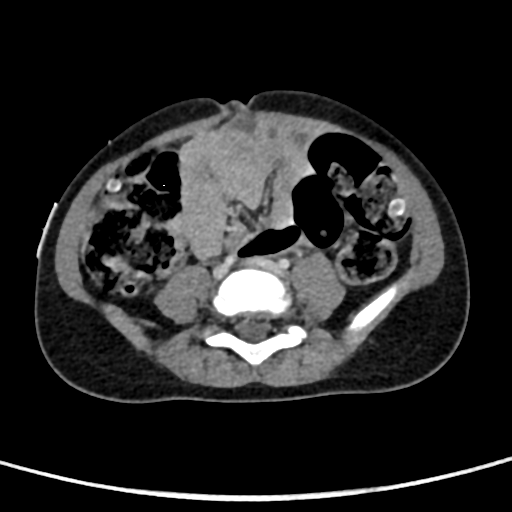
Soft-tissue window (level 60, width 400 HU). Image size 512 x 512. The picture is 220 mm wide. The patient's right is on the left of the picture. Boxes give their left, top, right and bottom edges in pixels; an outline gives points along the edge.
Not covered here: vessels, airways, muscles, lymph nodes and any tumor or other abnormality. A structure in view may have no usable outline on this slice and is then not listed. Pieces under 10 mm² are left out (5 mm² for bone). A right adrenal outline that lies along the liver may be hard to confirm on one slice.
CT, axial slice, 3-year-old female, contrast given.
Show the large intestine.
Outline (145, 149) (171, 149) (179, 154) (183, 206) (170, 222) (178, 245) (177, 256) (169, 268) (144, 283) (138, 295) (108, 293) (82, 261) (85, 216) (107, 179); left=146, top=285, right=156, bottom=295; outline (331, 131) (348, 132) (371, 145) (392, 167) (409, 199) (411, 225) (396, 245) (394, 268) (378, 281) (357, 285) (346, 283) (341, 279) (336, 264) (340, 246) (319, 249) (302, 237) (290, 248) (274, 255) (251, 258) (236, 255) (242, 244) (264, 228) (290, 223) (291, 189) (303, 176) (312, 172) (306, 160) (306, 149) (316, 136).
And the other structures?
Small intestine: outline (239, 114) (329, 128) (316, 134) (304, 149) (310, 171) (289, 188) (289, 222) (284, 225) (266, 223) (266, 217) (272, 210) (274, 179) (286, 164) (285, 158) (278, 156) (265, 179) (256, 209) (249, 208) (239, 199) (231, 199) (226, 205) (223, 234) (236, 230) (231, 221) (235, 217) (253, 235) (233, 252) (226, 253) (223, 249) (219, 255) (206, 260) (197, 259) (191, 250) (179, 269) (157, 279) (159, 274) (176, 263) (179, 255) (172, 222) (185, 206) (181, 148) (198, 132) (213, 130); left=298, top=239, right=310, bottom=246
Bones: outline (291, 326) (297, 326) (305, 332) (305, 336) (301, 339) (301, 341) (296, 345) (277, 349) (257, 364) (249, 362) (231, 347) (213, 346) (206, 341) (206, 339) (210, 336) (224, 332) (246, 343) (258, 344) (279, 334) (287, 334) (289, 332) (288, 329); outline (246, 269) (270, 273) (280, 281) (284, 288) (283, 299) (288, 301) (288, 304) (282, 311) (274, 313) (269, 310) (246, 310) (227, 315) (217, 309) (214, 299) (218, 295) (222, 283) (234, 272); outline (393, 287) (395, 288) (395, 293) (393, 297) (376, 316) (360, 328) (353, 329) (350, 327) (355, 317) (363, 309)
Skin surface: outline (270, 90) (313, 92) (358, 110) (400, 139) (437, 180) (461, 229) (469, 269) (469, 314) (454, 352) (430, 376) (402, 389) (289, 401) (120, 403) (94, 397) (68, 384) (51, 367) (41, 349) (34, 314) (39, 244) (58, 199) (81, 168) (106, 143) (150, 113) (188, 98) (229, 101)